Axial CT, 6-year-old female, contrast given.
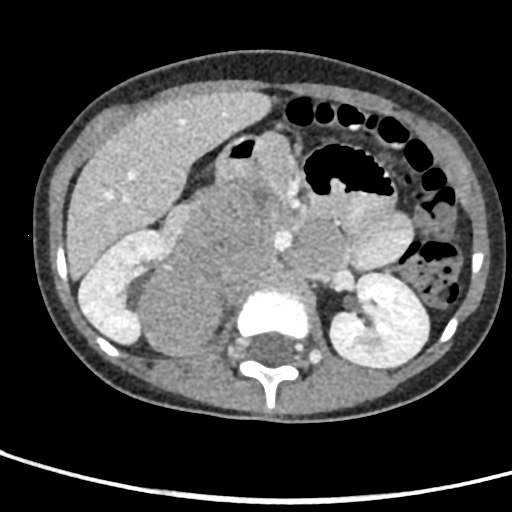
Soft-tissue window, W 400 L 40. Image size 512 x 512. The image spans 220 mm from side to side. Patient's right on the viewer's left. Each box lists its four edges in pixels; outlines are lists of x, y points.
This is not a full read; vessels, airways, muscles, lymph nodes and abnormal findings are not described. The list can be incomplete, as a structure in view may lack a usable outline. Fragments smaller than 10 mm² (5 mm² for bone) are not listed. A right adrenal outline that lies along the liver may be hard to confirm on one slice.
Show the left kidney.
Outline (367, 273) (386, 274) (402, 282) (415, 295) (427, 315) (429, 329) (424, 344) (415, 355) (398, 365) (360, 365) (342, 356) (333, 345) (330, 326) (336, 314) (351, 313) (364, 326) (373, 324) (356, 295) (357, 282).
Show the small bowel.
Outline (325, 143) (346, 144) (368, 152) (391, 177) (397, 206) (408, 218) (412, 235) (389, 263) (368, 269) (355, 267) (339, 221) (326, 216) (310, 198) (302, 163) (310, 151).
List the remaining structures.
Vertebral canal: left=250, top=334, right=292, bottom=365
Liver: outline (230, 92) (263, 94) (269, 99) (270, 107) (262, 117) (200, 155) (189, 167) (174, 201) (161, 215) (118, 237) (77, 279) (72, 279) (67, 256) (68, 216) (76, 185) (92, 156) (123, 127) (151, 110) (178, 100)
Pancreas: left=260, top=131, right=295, bottom=187
Duodenum: left=216, top=135, right=261, bottom=181; left=289, top=206, right=320, bottom=222
Large bowel: outline (297, 94) (331, 103) (346, 102) (368, 112) (393, 116) (428, 146) (457, 195) (455, 240) (462, 258) (457, 275) (459, 292) (449, 307) (438, 309) (428, 305) (396, 267) (396, 260) (418, 233) (414, 223) (416, 203) (412, 190) (403, 179) (402, 154) (354, 130) (317, 123) (304, 128) (291, 124) (283, 117) (282, 106)
Right kidney: outline (141, 230) (158, 232) (164, 240) (165, 254) (161, 260) (144, 263) (147, 269) (133, 277) (125, 288) (124, 306) (136, 313) (140, 327) (135, 340) (122, 343) (103, 333) (85, 316) (78, 300) (78, 291) (90, 269) (111, 247)
Bone: left=57, top=248, right=66, bottom=278; left=97, top=338, right=117, bottom=355; outline (266, 291) (275, 291) (279, 294) (288, 293) (291, 297) (295, 296) (303, 305) (307, 318) (307, 331) (302, 337) (295, 337) (277, 330) (263, 331) (248, 336) (241, 334) (238, 328) (238, 318) (248, 298) (256, 292); outline (246, 361) (254, 361) (267, 368) (278, 368) (284, 365) (288, 365) (295, 368) (298, 374) (294, 379) (283, 379) (277, 384) (274, 395) (274, 406) (270, 408) (267, 405) (266, 393) (262, 383) (255, 377) (247, 376) (242, 373) (240, 365); left=441, top=319, right=456, bottom=341; left=473, top=253, right=482, bottom=271
Body surface (skin): outline (246, 49) (318, 54) (399, 80) (445, 108) (465, 129) (483, 158) (510, 235) (510, 242) (507, 241) (510, 268) (497, 312) (484, 339) (460, 369) (430, 393) (368, 417) (323, 423) (278, 424) (189, 413) (147, 403) (115, 389) (78, 358) (54, 325) (36, 276) (32, 212) (40, 172) (58, 139) (87, 105) (128, 78) (187, 58)